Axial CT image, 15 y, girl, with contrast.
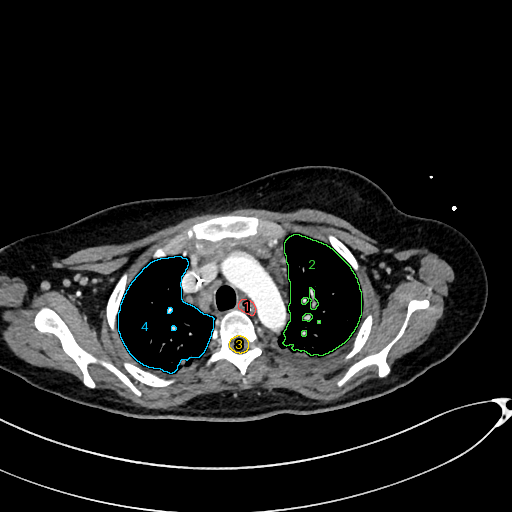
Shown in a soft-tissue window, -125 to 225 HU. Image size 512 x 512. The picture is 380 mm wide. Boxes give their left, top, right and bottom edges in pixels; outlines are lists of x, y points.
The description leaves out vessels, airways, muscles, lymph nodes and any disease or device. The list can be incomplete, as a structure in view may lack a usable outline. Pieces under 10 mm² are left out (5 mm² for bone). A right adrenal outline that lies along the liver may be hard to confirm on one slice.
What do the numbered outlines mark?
1: esophagus
2: left lung
3: spinal canal
4: right lung
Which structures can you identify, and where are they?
- Spinal canal: outline (237, 335) (245, 337) (248, 341) (247, 350) (241, 353) (235, 352) (229, 347) (230, 339)
- Right lung: outline (174, 256) (188, 261) (180, 283) (182, 300) (214, 319) (204, 352) (199, 357) (182, 359) (177, 369) (169, 373) (143, 365) (129, 353) (118, 331) (118, 312) (126, 290) (142, 269) (154, 260)
- Left lung: outline (293, 234) (332, 248) (350, 266) (361, 291) (361, 315) (357, 326) (344, 343) (323, 355) (310, 355) (303, 350) (293, 350) (292, 344) (286, 346) (282, 343) (285, 338) (283, 332) (290, 320) (290, 282) (284, 242) with a hole (310, 287) (318, 303) (314, 309) (310, 307) with a hole (306, 313) (312, 316) (308, 321) (302, 319)
- Esophagus: outline (241, 299) (246, 299) (253, 302) (256, 309) (253, 315) (250, 315) (238, 308) (238, 303)
- Skeleton: outline (46, 308) (53, 311) (62, 320) (67, 326) (78, 346) (95, 359) (95, 361) (91, 361) (86, 365) (88, 375) (94, 383) (93, 387) (90, 387) (84, 383) (84, 375) (82, 371) (76, 362) (64, 351) (60, 339) (55, 334) (51, 332) (41, 332) (36, 327) (34, 323) (36, 316) (39, 312); outline (103, 363) (112, 365) (122, 373) (140, 394) (138, 395) (135, 393) (129, 386) (124, 383); outline (124, 276) (126, 277) (125, 287) (114, 316) (112, 328) (108, 322) (107, 316) (108, 302) (116, 286); outline (127, 363) (169, 383) (164, 386) (148, 385) (134, 377) (126, 369) (125, 364); left=156, top=250, right=164, bottom=255; outline (225, 216) (255, 218) (257, 220) (256, 232) (252, 235) (241, 237) (223, 237) (216, 240) (196, 237) (196, 234) (193, 229) (195, 225) (201, 224) (214, 218); outline (233, 311) (241, 312) (249, 319) (253, 326) (255, 339) (251, 342) (244, 336) (236, 333) (229, 340) (228, 348) (235, 354) (244, 354) (254, 348) (259, 348) (261, 350) (261, 353) (248, 364) (243, 374) (237, 366) (225, 358) (221, 358) (215, 361) (211, 360) (212, 356) (221, 349) (220, 330) (222, 320) (227, 314); outline (330, 237) (335, 238) (349, 251) (357, 264) (356, 268) (331, 244); outline (425, 299) (429, 302) (429, 305) (426, 308) (416, 309) (410, 314) (403, 333) (391, 345) (385, 358) (385, 362) (389, 368) (389, 371) (385, 375) (381, 376) (379, 374) (378, 366) (375, 363) (370, 364) (359, 369) (342, 384) (339, 385) (338, 383) (346, 375) (353, 365) (368, 356) (379, 353) (395, 339) (406, 320) (408, 304) (412, 300) (422, 301); outline (368, 316) (371, 317) (371, 327) (367, 339) (356, 353) (350, 357) (347, 357) (353, 350) (360, 328)
- Outer skin contour: outline (303, 166) (331, 166) (360, 174) (376, 184) (403, 212) (442, 222) (470, 242) (485, 272) (485, 306) (474, 329) (448, 357) (403, 387) (369, 401) (312, 415) (280, 413) (253, 421) (127, 417) (69, 401) (0, 368) (1, 247) (27, 236) (62, 228) (119, 204) (214, 194) (274, 172)